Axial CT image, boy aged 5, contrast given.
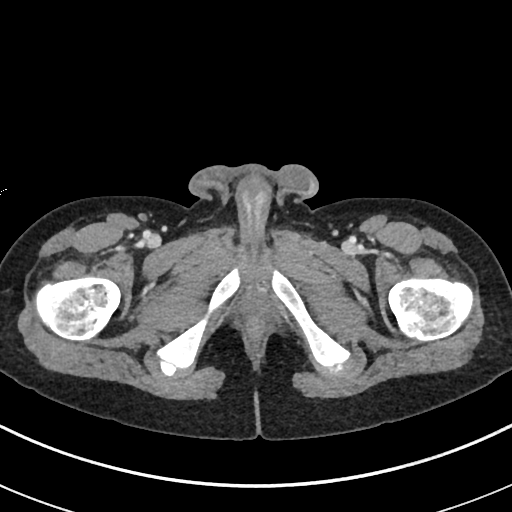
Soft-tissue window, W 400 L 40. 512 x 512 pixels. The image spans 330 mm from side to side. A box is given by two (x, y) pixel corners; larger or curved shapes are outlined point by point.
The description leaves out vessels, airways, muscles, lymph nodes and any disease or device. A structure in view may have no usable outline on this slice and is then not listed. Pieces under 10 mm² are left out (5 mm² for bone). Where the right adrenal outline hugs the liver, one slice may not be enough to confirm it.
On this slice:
| Label | Position |
|---|---|
| Right proximal femur | outline (83, 278) (99, 278) (112, 282) (118, 288) (120, 297) (108, 322) (99, 331) (85, 339) (71, 339) (58, 334) (44, 321) (38, 311) (36, 300) (39, 290) (46, 285) |
| Gonads (testes) | (207, 167)-(227, 178); (278, 165)-(317, 189) |
| Rectum | (246, 316)-(265, 339) |
| Left proximal femur | outline (434, 279) (465, 285) (472, 297) (469, 311) (457, 328) (447, 335) (427, 340) (411, 337) (399, 327) (389, 304) (389, 292) (399, 282) |
| Other bones | outline (204, 319) (206, 322) (193, 361) (186, 367) (177, 367) (171, 375) (165, 374) (162, 371) (160, 365) (163, 360) (158, 354) (158, 351); outline (234, 269) (237, 270) (239, 278) (239, 284) (237, 288) (220, 304) (210, 311) (210, 302) (216, 288) (220, 282); outline (274, 271) (277, 271) (290, 283) (303, 303) (311, 320) (349, 353) (348, 357) (340, 364) (340, 369) (337, 369) (337, 363) (331, 366) (325, 366) (315, 358) (299, 322) (274, 291) (272, 286) |
| Outer skin contour | outline (242, 164) (306, 168) (316, 180) (314, 198) (319, 204) (352, 198) (410, 198) (438, 206) (464, 222) (486, 243) (510, 280) (510, 373) (469, 395) (416, 417) (346, 435) (288, 443) (259, 438) (209, 441) (157, 435) (72, 409) (1, 375) (0, 261) (30, 226) (64, 204) (96, 196) (149, 196) (184, 203) (190, 199) (191, 181) (199, 171) (215, 165) |